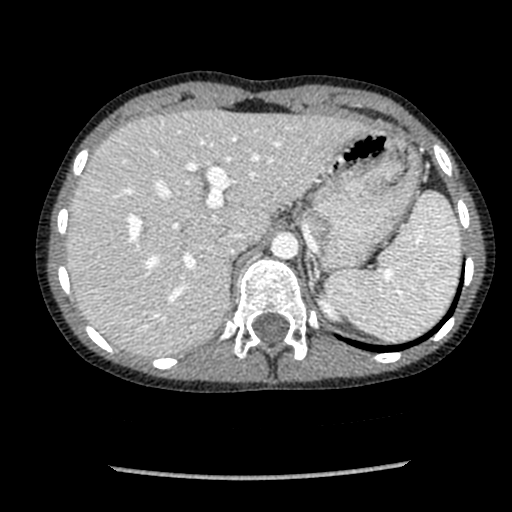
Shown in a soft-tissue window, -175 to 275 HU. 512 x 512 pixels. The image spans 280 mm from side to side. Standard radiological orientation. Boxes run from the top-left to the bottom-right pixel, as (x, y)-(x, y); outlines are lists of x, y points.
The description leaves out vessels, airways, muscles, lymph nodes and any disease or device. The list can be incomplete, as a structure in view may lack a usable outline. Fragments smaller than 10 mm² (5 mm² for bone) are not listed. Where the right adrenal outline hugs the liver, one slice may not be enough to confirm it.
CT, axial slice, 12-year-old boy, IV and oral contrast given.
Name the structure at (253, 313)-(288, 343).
Spinal canal.
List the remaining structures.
Left lung: (367, 346)-(394, 350)
Liver: outline (196, 109) (320, 115) (357, 122) (365, 129) (332, 154) (301, 196) (275, 209) (269, 215) (270, 224) (261, 240) (235, 257) (230, 272) (229, 305) (213, 335) (172, 355) (139, 355) (107, 339) (85, 316) (76, 300) (67, 262) (70, 208) (88, 163) (110, 135) (144, 118)
Spleen: outline (425, 190) (441, 194) (455, 216) (461, 248) (459, 279) (449, 305) (434, 325) (416, 337) (392, 342) (352, 324) (329, 300) (324, 282) (339, 270) (374, 270) (377, 257) (406, 225)
Stomach: outline (375, 131) (398, 136) (416, 152) (421, 165) (417, 191) (399, 223) (363, 262) (324, 269) (321, 252) (327, 227) (314, 210) (322, 174) (341, 149) (360, 136)
Pancreas: outline (308, 208) (323, 222) (324, 234) (321, 243) (319, 243) (314, 237) (306, 219) (305, 212)
Left adrenal gland: (306, 263)-(319, 296)
Left kidney: outline (320, 293) (323, 293) (331, 305) (338, 312) (341, 316) (342, 322) (336, 323) (327, 319) (322, 314) (317, 303) (318, 295)
Bones: (57, 209)-(68, 233); (58, 266)-(69, 293); (73, 150)-(87, 175); (86, 326)-(112, 352); (153, 357)-(176, 369); outline (265, 259) (285, 265) (297, 280) (306, 316) (304, 338) (307, 349) (302, 359) (296, 359) (294, 347) (284, 341) (290, 323) (277, 311) (260, 313) (253, 319) (251, 327) (259, 342) (250, 346) (241, 358) (234, 352) (240, 327) (237, 326) (228, 337) (221, 338) (226, 323) (233, 322) (238, 309) (241, 296) (238, 281) (241, 275) (242, 277) (251, 265); (309, 311)-(317, 327); (375, 353)-(400, 363); (433, 318)-(454, 340); (434, 145)-(451, 175); (457, 200)-(469, 227); (465, 258)-(473, 285)
Skin surface: outline (198, 70) (258, 80) (314, 74) (372, 83) (408, 100) (446, 137) (479, 188) (489, 212) (495, 244) (493, 274) (487, 294) (468, 332) (446, 356) (412, 375) (358, 387) (193, 393) (126, 381) (92, 365) (72, 348) (46, 307) (36, 271) (38, 223) (56, 172) (81, 129) (111, 99) (143, 83)